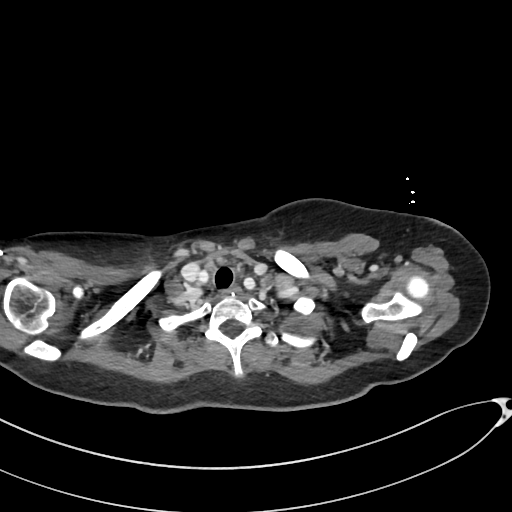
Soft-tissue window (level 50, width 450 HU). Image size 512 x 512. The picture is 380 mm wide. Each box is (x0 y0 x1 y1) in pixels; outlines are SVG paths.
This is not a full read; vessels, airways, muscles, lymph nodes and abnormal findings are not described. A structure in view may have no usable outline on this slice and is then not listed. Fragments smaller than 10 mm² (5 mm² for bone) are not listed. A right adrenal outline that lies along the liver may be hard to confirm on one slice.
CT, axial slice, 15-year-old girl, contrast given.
Structures:
- Spinal canal: outline M231 319L237 320L241 324L240 333L234 337H229L225 335L222 329L223 323Z
- Esophagus: outline M235 284L240 286L243 292L242 297H220L218 295L219 291L226 290Z; about 1.3 cm² on this slice
- Skeleton: outline M16 278H24L41 291L49 292L55 301L53 313L46 318L47 326L37 333H29L16 327L4 311L3 300L5 290L8 284Z; outline M36 340H40L49 346L56 348L60 353L59 356L55 359L50 360L43 359L27 353L25 351V348Z; (73 287 81 297); outline M152 271H158L160 273L157 281L152 288L125 315L107 329L96 335L89 337L81 336L83 330L104 316L123 295Z; outline M206 302L210 305L211 308L208 313L195 319L185 321L169 331L161 327L159 321L162 318H167L173 315L182 316L188 314L195 309L201 307Z; outline M231 297L248 307L250 306L249 301L251 298L260 302L264 306L260 309H249L251 312L249 325L232 315L224 320L217 328L232 340L252 325L258 326L261 330V333L258 336L249 339L241 347L239 356L241 373L237 374L234 370V364L229 350L220 342L210 340L205 335L209 328L210 317L214 307L225 298Z; (268 336 277 345); outline M278 250L286 251L300 261L306 269L308 276L297 277L280 267L275 260V255Z; outline M285 333L303 339H311L312 342L309 345L298 347L285 341L282 338L283 334Z; outline M301 297L309 298L314 303L313 309L308 314H304L294 307V304Z; outline M397 292L408 300L417 304L421 308V311L416 315L395 320L374 319L369 322L364 320L362 317V310L367 304L387 303L392 299Z; outline M408 333L414 334L417 341L409 354L405 358L400 360L396 356Z; outline M415 277L422 279L427 284V292L421 297H415L408 290V284L411 279Z
- Outer skin contour: outline M310 198L415 214L456 230L480 255L489 277L487 308L475 334L439 363L415 377L380 385L342 403L291 411L199 407L176 413H151L52 393L0 366L1 237L23 238L48 232L165 236L249 220L284 204Z